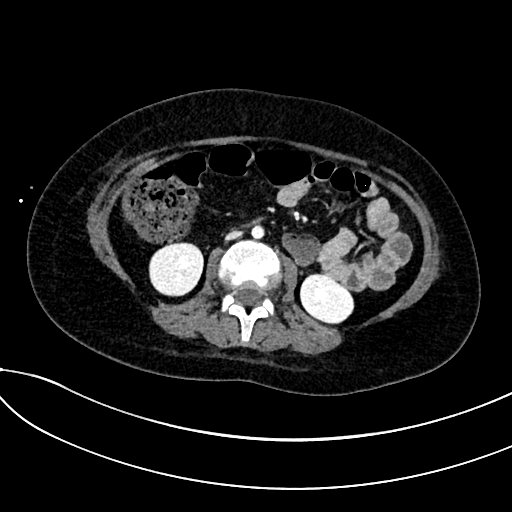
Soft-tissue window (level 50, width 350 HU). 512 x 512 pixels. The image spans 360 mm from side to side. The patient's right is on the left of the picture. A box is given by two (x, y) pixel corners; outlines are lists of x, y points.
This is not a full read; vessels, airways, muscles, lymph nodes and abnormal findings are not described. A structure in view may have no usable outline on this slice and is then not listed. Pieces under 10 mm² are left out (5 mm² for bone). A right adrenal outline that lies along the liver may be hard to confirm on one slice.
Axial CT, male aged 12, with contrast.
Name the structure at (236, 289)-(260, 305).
Vertebral canal.
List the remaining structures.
Large bowel: outline (154, 166) (164, 166) (193, 188) (199, 196) (192, 231) (183, 239) (167, 244) (155, 244) (144, 240) (130, 228) (122, 215) (122, 198) (126, 188) (138, 175); (282, 232)-(319, 265)
Right kidney: (148, 242)-(203, 297)
Small bowel: outline (232, 142) (252, 150) (304, 150) (314, 159) (330, 159) (371, 177) (379, 189) (375, 197) (388, 200) (399, 216) (399, 228) (410, 237) (413, 245) (409, 262) (395, 272) (395, 284) (383, 291) (368, 287) (355, 292) (325, 274) (316, 261) (322, 245) (342, 226) (351, 230) (358, 239) (356, 245) (342, 256) (344, 262) (361, 266) (363, 254) (370, 251) (375, 258) (380, 253) (380, 246) (386, 240) (366, 225) (367, 207) (373, 197) (366, 197) (353, 189) (342, 193) (327, 182) (319, 182) (299, 204) (285, 207) (276, 202) (279, 189) (265, 180) (253, 161) (242, 177) (205, 171) (199, 188) (185, 182) (174, 171) (174, 163) (182, 154) (190, 151) (204, 153) (213, 146)
Duodenum: outline (257, 216) (263, 216) (264, 219) (251, 227) (230, 230) (230, 228) (234, 224)
Left kidney: (300, 274)-(353, 324)
Bone: (220, 241)-(278, 286); outline (227, 296) (231, 296) (233, 299) (233, 303) (238, 306) (241, 306) (248, 316) (255, 308) (261, 306) (265, 300) (268, 300) (272, 305) (271, 313) (268, 312) (267, 316) (258, 317) (254, 321) (247, 340) (244, 340) (242, 338) (242, 324) (240, 319) (236, 315) (230, 313) (227, 309) (223, 309) (223, 302)
Body surface (skin): outline (216, 88) (261, 90) (342, 106) (404, 140) (437, 171) (455, 198) (469, 230) (480, 283) (479, 307) (471, 331) (449, 360) (432, 371) (405, 381) (339, 397) (321, 397) (291, 393) (249, 381) (202, 381) (137, 371) (83, 347) (46, 314) (30, 282) (26, 244) (36, 203) (57, 170) (85, 142) (126, 114) (168, 98)